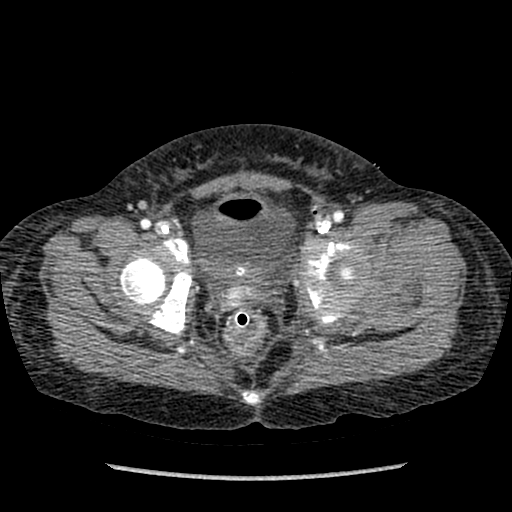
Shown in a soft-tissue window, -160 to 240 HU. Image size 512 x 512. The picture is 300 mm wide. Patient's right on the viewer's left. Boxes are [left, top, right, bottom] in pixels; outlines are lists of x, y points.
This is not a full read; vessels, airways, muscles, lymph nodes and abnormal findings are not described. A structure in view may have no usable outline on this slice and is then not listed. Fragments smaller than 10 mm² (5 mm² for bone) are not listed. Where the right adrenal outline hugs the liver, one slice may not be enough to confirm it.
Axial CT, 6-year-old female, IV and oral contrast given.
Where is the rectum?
At [226, 308, 263, 346].
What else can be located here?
Right femoral head: [121, 260, 163, 303]
Uterus and cervix: [212, 285, 248, 309]
Large intestine: [219, 199, 261, 221]
Urinary bladder: [227, 256, 253, 279]
Other bones: outline 180,272 186,273 190,277 191,283 185,301 183,327 177,332 171,332 153,324 151,321 154,317 154,314 162,310 160,306 164,302 172,288 174,277; [165, 239, 187, 262]; [244, 393, 257, 402]; [310, 292, 319, 307]; outline 331,243 334,245 342,244 346,247 343,247 341,249 335,248 333,252 327,257 329,261 322,274 323,277 321,278 317,271 318,269 311,262 319,260 323,255 326,255
Outer skin contour: outline 248,123 298,128 334,141 364,157 400,184 436,192 460,203 481,219 510,250 510,298 491,355 471,387 444,401 394,417 346,415 330,423 301,429 248,425 227,431 174,429 121,415 95,413 59,401 38,388 22,359 1,299 1,236 45,206 96,191 128,165 171,140 207,128